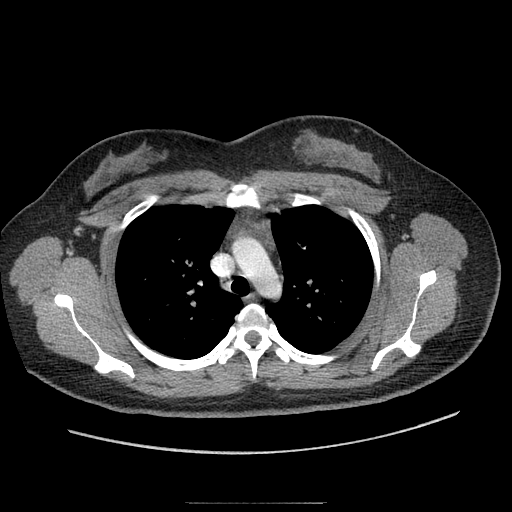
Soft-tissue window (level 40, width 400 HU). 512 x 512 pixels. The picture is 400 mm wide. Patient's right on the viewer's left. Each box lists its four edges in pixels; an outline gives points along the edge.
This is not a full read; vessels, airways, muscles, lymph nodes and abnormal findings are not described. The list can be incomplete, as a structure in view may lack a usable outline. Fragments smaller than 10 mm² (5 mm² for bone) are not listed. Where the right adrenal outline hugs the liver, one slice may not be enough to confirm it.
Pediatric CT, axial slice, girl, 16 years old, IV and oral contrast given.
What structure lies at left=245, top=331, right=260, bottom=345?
Spinal canal.
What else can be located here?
- Right breast: outline (140, 129) (174, 130) (200, 136) (215, 146) (215, 158) (205, 167) (131, 179) (79, 211) (64, 211) (58, 206) (54, 195) (56, 184) (75, 158) (101, 140); about 44.5 cm² on this slice
- Right lung: outline (172, 206) (201, 206) (207, 210) (228, 208) (233, 212) (219, 246) (209, 258) (209, 269) (222, 291) (234, 294) (232, 283) (239, 276) (247, 281) (249, 287) (246, 293) (236, 294) (241, 307) (233, 316) (227, 332) (206, 353) (189, 359) (163, 353) (140, 338) (124, 314) (116, 285) (116, 258) (128, 225) (147, 212) with a hole (186, 258) (194, 263) (190, 268) (183, 262) with a hole (198, 279) (204, 281) (201, 288) (195, 283) with a hole (190, 287) (194, 287) (196, 292) (186, 298) (185, 292) with a hole (191, 299) (198, 304) (194, 308) (189, 304); about 87.5 cm² on this slice
- Esophagus: left=244, top=295, right=260, bottom=302
- Left breast: outline (303, 116) (353, 120) (381, 134) (394, 144) (400, 154) (402, 168) (399, 177) (391, 185) (376, 186) (338, 173) (275, 169) (248, 159) (245, 146) (254, 131) (272, 122); about 47.7 cm² on this slice
- Left lung: outline (311, 205) (326, 208) (354, 226) (367, 245) (373, 266) (369, 300) (358, 323) (347, 336) (320, 353) (303, 351) (285, 339) (266, 311) (282, 298) (284, 290) (284, 270) (272, 234) (272, 216) with a hole (309, 277) (313, 280) (311, 287) (305, 282); about 70.5 cm² on this slice
- Skeleton: outline (57, 294) (68, 295) (72, 299) (73, 314) (79, 326) (95, 342) (97, 342) (98, 346) (103, 352) (129, 365) (134, 374) (133, 377) (131, 377) (121, 370) (114, 369) (106, 373) (103, 373) (95, 368) (99, 360) (99, 354) (96, 347) (76, 327) (70, 310) (64, 306) (59, 306) (56, 304) (54, 298); outline (151, 196) (156, 197) (155, 201) (144, 211) (133, 218) (125, 226) (121, 227) (120, 226) (126, 215) (132, 211) (135, 206) (147, 201); outline (270, 324) (273, 324) (279, 335) (297, 350) (306, 354) (327, 356) (330, 359) (320, 364) (300, 363) (291, 357) (288, 361) (284, 361) (276, 353) (281, 346) (270, 338) (271, 343) (257, 360) (254, 376) (248, 357) (241, 349) (234, 346) (236, 337) (234, 336) (226, 346) (233, 353) (224, 363) (216, 360) (214, 363) (194, 370) (173, 370) (162, 367) (147, 358) (131, 340) (133, 338) (147, 349) (167, 358) (194, 360) (208, 354) (228, 334) (232, 327) (237, 331) (241, 327) (252, 325) (267, 329) with a hole (251, 330) (255, 330) (262, 337) (255, 347) (251, 347) (244, 340) (244, 336); outline (251, 187) (253, 188) (255, 193) (256, 200) (259, 206) (258, 207) (247, 204) (242, 204) (238, 206) (229, 206) (227, 204) (227, 198) (229, 195) (242, 195); left=233, top=184, right=246, bottom=192; outline (250, 304) (256, 304) (261, 307) (263, 309) (265, 317) (264, 318) (258, 312) (255, 312) (253, 308) (251, 308) (243, 318) (239, 320) (237, 317) (240, 312); outline (297, 194) (308, 196) (316, 199) (319, 202) (293, 205) (292, 204); outline (349, 211) (352, 211) (360, 216) (369, 226) (374, 235) (379, 254) (378, 279) (376, 267) (368, 243); outline (432, 270) (436, 274) (436, 279) (432, 284) (426, 286) (419, 296) (415, 310) (415, 318) (413, 320) (409, 334) (410, 339) (415, 344) (419, 345) (419, 350) (415, 354) (408, 356) (400, 347) (392, 348) (384, 354) (377, 367) (373, 370) (371, 367) (376, 354) (380, 350) (393, 344) (398, 340) (409, 327) (414, 312) (416, 295) (420, 290) (419, 277) (423, 273)
- Outer skin contour: outline (300, 115) (339, 116) (369, 126) (452, 182) (484, 215) (499, 258) (499, 290) (483, 338) (460, 365) (415, 391) (369, 405) (289, 415) (203, 418) (112, 411) (63, 393) (30, 372) (18, 349) (2, 296) (1, 230) (36, 199) (75, 157) (105, 138) (131, 130) (168, 128) (231, 140) (271, 122)